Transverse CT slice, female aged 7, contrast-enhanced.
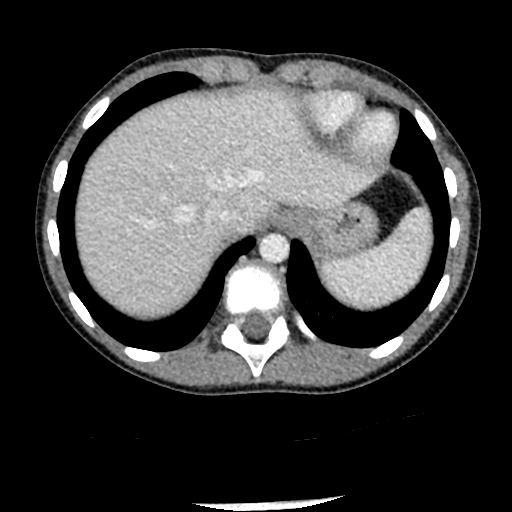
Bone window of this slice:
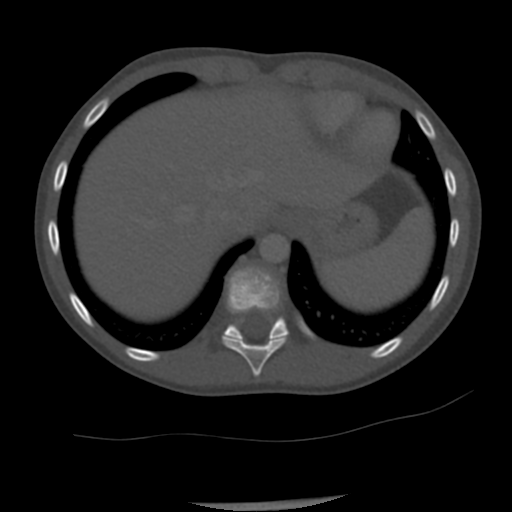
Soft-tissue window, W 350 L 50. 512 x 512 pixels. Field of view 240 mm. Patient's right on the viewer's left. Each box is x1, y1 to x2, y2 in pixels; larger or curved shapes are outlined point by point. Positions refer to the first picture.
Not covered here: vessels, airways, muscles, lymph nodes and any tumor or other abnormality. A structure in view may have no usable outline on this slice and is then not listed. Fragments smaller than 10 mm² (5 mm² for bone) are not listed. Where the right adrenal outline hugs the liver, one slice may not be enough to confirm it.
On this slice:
[{"structure": "right lung", "location": ["outline [171, 72, 189, 74, 196, 81, 130, 113, 99, 140, 83, 162, 71, 216, 75, 256, 83, 279, 114, 312, 140, 324, 157, 324, 173, 318, 195, 300, 227, 251, 249, 238, 253, 244, 225, 272, 221, 294, 197, 333, 180, 347, 154, 350, 127, 345, 111, 335, 92, 316, 74, 290, 62, 259, 58, 205, 68, 166, 84, 135, 117, 98, 145, 80]"]},
{"structure": "liver", "location": ["outline [255, 80, 279, 81, 287, 87, 294, 96, 305, 130, 320, 148, 351, 166, 381, 168, 383, 176, 334, 207, 275, 205, 262, 225, 231, 240, 220, 250, 195, 294, 172, 315, 145, 321, 122, 313, 92, 287, 78, 254, 74, 212, 86, 163, 116, 127, 151, 104, 187, 91, 240, 85]"]},
{"structure": "spinal canal", "location": ["x1=240 y1=311 x2=269 y2=338"]},
{"structure": "esophagus", "location": ["x1=272 y1=205 x2=296 y2=230"]},
{"structure": "left lung", "location": ["outline [402, 111, 411, 115, 431, 145, 445, 185, 449, 233, 441, 276, 425, 306, 396, 335, 363, 347, 335, 343, 309, 327, 288, 292, 288, 265, 294, 241, 305, 249, 321, 289, 334, 302, 356, 314, 377, 314, 411, 296, 424, 281, 434, 255, 436, 222, 432, 206, 416, 176, 393, 161, 400, 137]"]},
{"structure": "stomach", "location": ["outline [353, 200, 370, 206, 379, 222, 376, 240, 363, 249, 336, 257, 321, 257, 310, 239, 303, 232, 294, 229, 298, 221, 296, 208, 330, 210]"]},
{"structure": "heart", "location": ["outline [322, 85, 363, 88, 395, 106, 399, 118, 397, 138, 382, 165, 368, 167, 349, 163, 325, 149, 312, 136, 298, 107, 296, 94, 304, 87]"]},
{"structure": "spleen", "location": ["outline [415, 206, 426, 209, 433, 235, 429, 258, 415, 285, 394, 302, 371, 310, 356, 309, 335, 298, 320, 278, 319, 263, 355, 254, 381, 243]"]},
{"structure": "skeleton", "location": ["x1=47 y1=220 x2=59 y2=255", "x1=53 y1=160 x2=67 y2=191", "x1=69 y1=292 x2=93 y2=326", "x1=83 y1=98 x2=108 y2=128", "x1=125 y1=348 x2=159 y2=361", "outline [279, 317, 283, 318, 288, 331, 286, 340, 267, 358, 259, 374, 255, 376, 246, 359, 241, 354, 227, 347, 222, 342, 223, 333, 230, 324, 234, 324, 247, 344, 263, 345, 268, 341, 268, 336, 272, 325]", "x1=227 y1=267 x2=279 y2=312", "x1=298 y1=319 x2=313 y2=337", "x1=370 y1=337 x2=402 y2=358", "x1=415 y1=110 x2=435 y2=139", "x1=429 y1=275 x2=449 y2=310", "x1=444 y1=168 x2=456 y2=196", "x1=450 y1=218 x2=460 y2=247"]},
{"structure": "outer skin contour", "location": ["outline [181, 48, 225, 48, 266, 54, 318, 52, 362, 60, 403, 81, 445, 126, 463, 152, 475, 178, 480, 201, 479, 241, 471, 280, 459, 307, 444, 329, 419, 354, 392, 372, 346, 391, 202, 395, 170, 389, 121, 368, 94, 348, 64, 317, 46, 285, 36, 246, 36, 207, 46, 163, 76, 115, 117, 74, 145, 56]"]}]